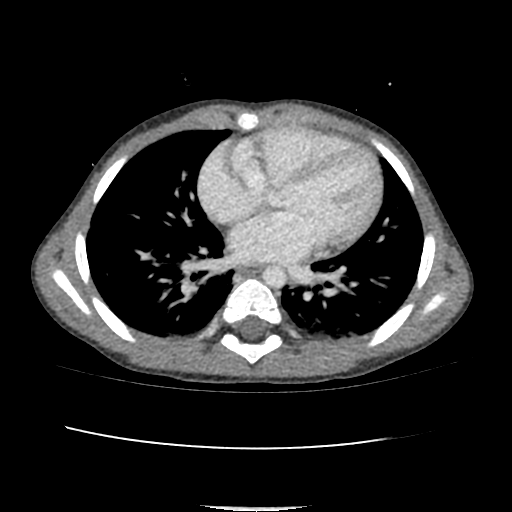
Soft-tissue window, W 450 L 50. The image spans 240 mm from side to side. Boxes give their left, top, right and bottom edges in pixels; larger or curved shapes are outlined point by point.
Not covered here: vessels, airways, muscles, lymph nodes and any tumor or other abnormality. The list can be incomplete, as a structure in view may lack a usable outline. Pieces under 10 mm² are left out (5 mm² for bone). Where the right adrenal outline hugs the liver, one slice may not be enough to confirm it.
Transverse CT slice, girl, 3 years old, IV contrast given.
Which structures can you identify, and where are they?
Vertebral canal at outline (249, 316) (256, 316) (263, 321) (263, 334) (258, 339) (255, 340) (246, 339) (240, 332) (240, 325) (242, 321). Right lung at outline (201, 130) (229, 132) (204, 157) (197, 171) (195, 187) (187, 191) (189, 201) (198, 204) (204, 219) (219, 233) (223, 243) (221, 254) (216, 257) (206, 245) (199, 243) (195, 250) (186, 250) (177, 259) (168, 251) (158, 256) (153, 247) (131, 249) (139, 262) (160, 270) (164, 267) (176, 270) (174, 276) (160, 275) (153, 281) (164, 286) (157, 292) (155, 304) (160, 304) (176, 287) (179, 289) (181, 296) (160, 310) (165, 310) (166, 314) (174, 306) (193, 300) (210, 278) (219, 281) (228, 274) (229, 281) (225, 285) (230, 288) (223, 302) (201, 326) (193, 324) (184, 329) (169, 329) (155, 324) (141, 329) (118, 315) (94, 282) (86, 249) (92, 217) (114, 179) (137, 154) (175, 134) with a hole (183, 167) (190, 174) (180, 191) (183, 198) (178, 201) (173, 195) (173, 188) (179, 184) with a hole (186, 204) (189, 215) (196, 219) (192, 228) (188, 228) (178, 215) (178, 210); area 37.0 cm². Left lung at outline (384, 162) (405, 187) (421, 227) (419, 264) (409, 290) (390, 311) (376, 296) (374, 303) (378, 321) (367, 326) (356, 326) (350, 316) (361, 318) (362, 315) (348, 307) (342, 307) (333, 321) (322, 320) (301, 309) (287, 309) (282, 303) (284, 291) (289, 293) (290, 300) (298, 297) (304, 304) (318, 301) (324, 312) (334, 298) (352, 296) (361, 300) (368, 284) (383, 288) (388, 293) (390, 291) (392, 286) (383, 280) (392, 280) (392, 275) (352, 272) (351, 263) (332, 261) (360, 240) (378, 217) (386, 191) with a hole (387, 215) (391, 223) (401, 224) (396, 230) (379, 228); area 16.0 cm². Heart at outline (272, 127) (307, 127) (333, 132) (361, 144) (377, 160) (382, 179) (379, 206) (362, 233) (342, 250) (301, 263) (252, 259) (229, 243) (202, 206) (198, 181) (213, 150) (239, 134); area 44.2 cm². Esophagus at left=236, top=264, right=261, bottom=273. Bone: outline (56, 270) (60, 270) (65, 275) (87, 306) (89, 313) (84, 312) (72, 298) (58, 285) (53, 277) (53, 274); outline (78, 234) (80, 234) (83, 237) (85, 245) (85, 253) (88, 266) (87, 282) (85, 282) (82, 279) (78, 271) (75, 259) (75, 241); outline (122, 158) (125, 159) (122, 165) (103, 193) (95, 202) (93, 199) (94, 192) (101, 178) (115, 162); outline (93, 298) (98, 299) (125, 326) (128, 333) (133, 338) (133, 341) (122, 338) (111, 329) (96, 310) (93, 304); outline (227, 334) (234, 336) (240, 344) (261, 345) (271, 335) (278, 336) (281, 343) (275, 349) (262, 355) (251, 363) (242, 355) (227, 348) (221, 342) (224, 336); outline (248, 279) (258, 281) (269, 290) (275, 300) (276, 307) (279, 312) (280, 319) (278, 322) (272, 323) (251, 313) (233, 322) (229, 322) (224, 318) (223, 314) (231, 294) (240, 284); left=238, top=113, right=257, bottom=129; outline (409, 304) (411, 304) (412, 307) (403, 323) (386, 339) (374, 345) (370, 345) (369, 344) (377, 330) (399, 310); outline (373, 141) (380, 143) (386, 147) (401, 162) (411, 180) (413, 186) (412, 192); outline (430, 235) (434, 240) (435, 246) (432, 266) (423, 284) (420, 287) (418, 287) (418, 274) (421, 265) (424, 241) (426, 237); left=424, top=294, right=444, bottom=312. Body surface (skin) at outline (210, 99) (315, 101) (361, 116) (390, 134) (419, 169) (469, 266) (471, 296) (457, 321) (427, 346) (376, 371) (350, 379) (305, 385) (220, 385) (145, 375) (118, 365) (62, 327) (45, 309) (34, 288) (32, 264) (40, 244) (95, 165) (117, 140) (163, 112).